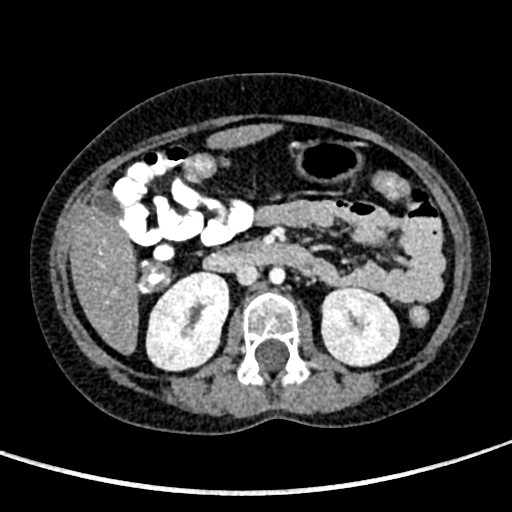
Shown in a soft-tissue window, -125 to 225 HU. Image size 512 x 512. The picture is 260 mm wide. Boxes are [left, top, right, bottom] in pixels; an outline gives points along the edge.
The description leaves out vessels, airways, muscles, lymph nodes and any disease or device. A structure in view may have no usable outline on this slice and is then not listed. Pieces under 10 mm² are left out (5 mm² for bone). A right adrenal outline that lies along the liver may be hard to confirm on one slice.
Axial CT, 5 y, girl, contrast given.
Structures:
Vertebral canal at [255, 339, 288, 371]. Liver: outline 83,203 98,216 117,224 133,249 138,315 135,348 130,354 116,350 99,335 74,287 70,239 79,206; [205, 124, 281, 149]. Gallbladder at [92, 190, 124, 219]. Stomach: [296, 141, 362, 182]. Duodenum at outline 251,240 259,240 266,244 290,243 298,245 316,259 322,258 331,263 336,269 337,278 334,282 325,281 282,262 246,265 234,272 204,269 203,260 207,256 229,246. Small bowel: outline 177,142 187,144 192,151 179,167 174,166 147,185 148,189 141,198 148,211 147,230 158,225 157,210 152,200 156,195 165,196 179,215 189,210 171,195 172,182 178,174 191,189 213,196 227,206 232,199 245,200 257,209 303,199 317,201 348,197 375,202 399,217 405,214 405,198 415,185 429,193 439,212 443,234 441,253 445,258 441,273 443,291 436,299 425,303 416,300 406,303 383,291 374,293 361,287 328,285 335,283 339,274 357,268 370,258 389,270 402,267 392,254 405,254 398,244 400,233 397,229 380,246 371,247 354,239 351,226 338,218 334,219 332,226 315,223 310,227 280,223 253,226 235,233 222,243 209,246 202,242 199,234 180,240 161,238 148,245 135,242 117,221 125,214 126,207 112,188 147,151. Large bowel at [137, 242, 174, 294]; [182, 152, 230, 182]; [371, 169, 410, 201]; [408, 305, 429, 327]. Right kidney at outline 195,273 216,274 227,286 228,310 220,329 219,343 212,356 200,365 179,371 160,368 151,361 147,352 150,315 156,303 171,287. Left kidney: outline 341,288 354,288 377,296 395,316 399,338 390,353 381,361 353,366 339,361 329,351 322,335 323,306 326,297. Bone: outline 265,294 281,296 292,304 295,311 295,323 298,331 297,354 308,372 307,377 299,383 295,380 284,383 284,377 289,372 286,365 290,354 287,345 273,336 266,337 254,350 254,358 258,365 257,374 261,378 261,383 245,384 238,378 238,371 246,356 244,312 254,299. Body surface (skin): outline 255,72 301,74 358,90 405,116 446,152 471,186 489,237 489,293 479,331 461,366 437,392 405,411 365,427 328,429 274,420 217,437 167,435 131,427 86,399 67,379 46,344 30,288 30,243 36,218 51,187 71,160 127,110 160,92 191,81.